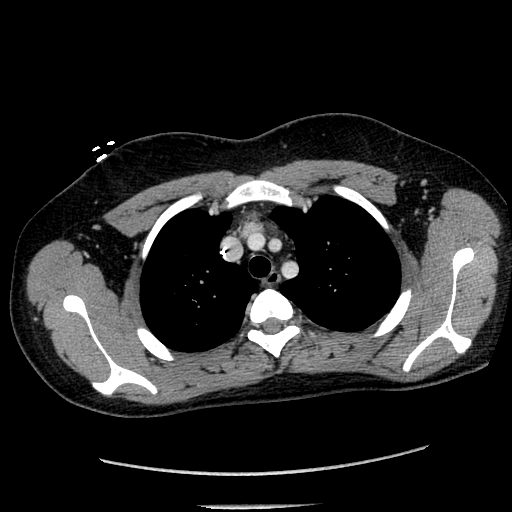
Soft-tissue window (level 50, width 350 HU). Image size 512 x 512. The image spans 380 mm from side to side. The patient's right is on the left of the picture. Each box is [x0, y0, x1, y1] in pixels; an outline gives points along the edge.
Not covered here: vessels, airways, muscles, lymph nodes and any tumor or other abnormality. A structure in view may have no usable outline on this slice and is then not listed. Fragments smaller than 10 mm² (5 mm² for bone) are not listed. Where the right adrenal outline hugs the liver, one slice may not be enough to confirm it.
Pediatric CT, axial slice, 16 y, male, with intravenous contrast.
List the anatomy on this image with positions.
[{"structure": "vertebral canal", "location": ["outline 269,318 276,318 280,321 280,329 278,331 269,333 264,329 263,324"]},
{"structure": "right lung", "location": ["outline 187,210 198,210 211,218 228,215 230,221 219,240 218,253 225,262 238,266 257,284 257,289 245,304 239,328 218,345 201,351 181,351 163,343 146,322 140,302 142,273 156,237 167,222"]},
{"structure": "left lung", "location": ["outline 325,196 346,200 363,209 389,239 399,261 399,290 393,304 372,323 355,331 331,329 313,321 280,290 287,280 300,272 300,265 295,242 276,222 273,214 279,208 306,214"]},
{"structure": "esophagus", "location": ["[265, 271, 280, 285]"]},
{"structure": "bone", "location": ["outline 68,295 75,295 84,303 91,328 97,340 112,361 116,365 135,372 145,378 155,387 155,393 152,393 142,385 131,382 120,384 111,393 108,394 101,392 93,385 95,382 102,383 106,381 110,376 111,368 104,353 94,340 85,319 79,313 68,311 64,308 63,300", "outline 140,329 148,331 160,342 166,349 171,359 162,359 153,354 142,343 139,338 138,330", "outline 198,195 200,197 194,203 175,213 161,226 144,255 142,251 146,239 160,216 168,208 180,200", "outline 260,180 275,184 287,190 287,196 291,200 291,204 289,205 273,199 250,199 229,206 227,198 231,193 248,182", "outline 293,325 296,326 299,329 299,331 282,346 277,356 275,356 248,337 248,333 251,330 260,331 264,335 273,335", "outline 269,289 277,292 287,300 291,306 291,316 287,319 280,319 270,316 263,321 256,323 251,319 250,316 251,307 255,299 262,292", "outline 337,187 344,187 357,192 381,214 387,226 385,227 371,213 355,201 339,194 336,191", "outline 407,291 410,293 410,299 401,319 389,331 381,335 376,335 400,296", "outline 468,247 471,248 474,255 471,261 464,264 457,273 455,279 455,297 453,301 450,321 452,329 458,335 470,340 469,345 462,352 459,352 456,350 450,339 444,336 438,336 433,339 415,357 409,369 405,370 404,364 409,355 445,321 447,311 452,300 454,286 452,267 453,257 456,252"]},
{"structure": "body surface (skin)", "location": ["outline 332,112 367,116 448,150 472,164 502,197 510,218 510,293 493,349 481,368 417,389 346,391 287,401 210,407 159,417 118,417 85,409 65,400 44,382 20,348 10,317 14,253 24,226 36,212 81,175 99,155 125,142 164,132 249,138 298,118"]}]